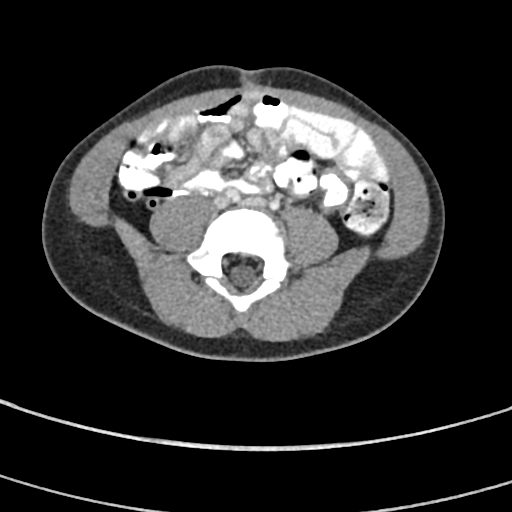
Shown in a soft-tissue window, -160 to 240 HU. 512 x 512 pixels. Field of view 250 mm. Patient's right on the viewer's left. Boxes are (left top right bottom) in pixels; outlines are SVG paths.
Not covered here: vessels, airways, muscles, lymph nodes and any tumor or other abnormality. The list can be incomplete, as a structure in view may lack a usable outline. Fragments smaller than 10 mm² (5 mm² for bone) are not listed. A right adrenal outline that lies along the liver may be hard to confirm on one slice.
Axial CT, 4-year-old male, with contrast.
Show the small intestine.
Outline M239 92L271 94L319 114L356 124L375 145L388 180L351 179L335 160L319 158L307 146L297 144L272 166L274 190L267 195H246L226 188L207 196L161 182L136 188L119 182L122 156L127 150L138 147V139L148 124Z.
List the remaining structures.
- Large intestine: outline M154 185H163L177 190H187L190 192L191 195H177L172 200L163 198L160 200L159 206L154 210H150L144 200L141 198L133 202L127 200L123 196V191L125 189L136 190Z; (129 137 136 147); outline M297 146L307 148L317 160L333 161L338 170L352 182L360 179L385 182L390 191L391 208L383 227L372 235L355 233L344 225L336 211L328 215L310 198H296L283 192L274 182L273 170Z
- Skeleton: outline M243 208L261 212L271 220L277 229L276 235L283 243V258L288 265L277 288L251 302L245 310L239 311L228 298L206 282L209 277L195 269L188 261V256L200 248L207 229L214 220L227 211Z with a hole M230 251L256 254L264 260L263 276L266 279L249 295L231 296L216 279L222 274L221 257Z
- Outer skin contour: outline M211 65L288 67L321 76L346 89L383 116L416 147L429 165L444 207L439 255L419 296L397 320L379 333L340 349L283 361L209 359L170 349L102 319L76 302L57 281L43 248L42 217L48 190L62 161L90 132L155 86L188 70Z